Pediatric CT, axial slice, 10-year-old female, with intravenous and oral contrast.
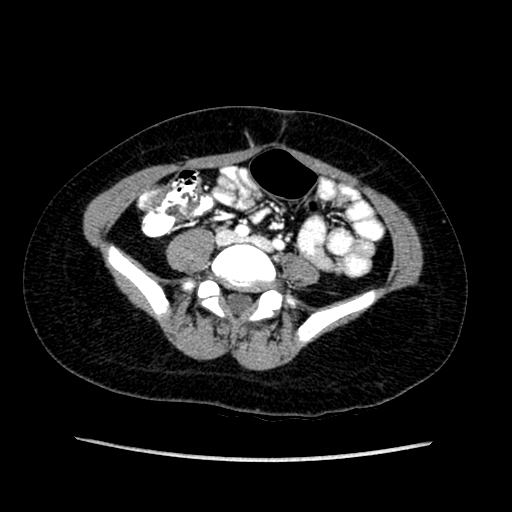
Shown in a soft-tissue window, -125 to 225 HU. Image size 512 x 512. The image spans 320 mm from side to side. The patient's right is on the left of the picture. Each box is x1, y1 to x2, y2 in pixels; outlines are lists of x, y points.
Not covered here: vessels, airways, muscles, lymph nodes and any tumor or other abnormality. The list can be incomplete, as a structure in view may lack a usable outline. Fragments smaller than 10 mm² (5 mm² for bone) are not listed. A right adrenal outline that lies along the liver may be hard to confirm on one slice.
Outlined structures:
Large intestine: outline [185, 168, 195, 169, 200, 175, 201, 194, 195, 208, 185, 219, 163, 235, 156, 237, 147, 235, 142, 230, 142, 214, 136, 206, 139, 196, 151, 186, 166, 181, 176, 172]; outline [271, 147, 286, 149, 317, 173, 318, 180, 313, 194, 318, 201, 318, 208, 314, 212, 307, 211, 301, 199, 287, 200, 268, 193, 251, 177, 247, 169, 248, 161, 257, 153]; about 23.0 cm² on this slice
Small intestine: outline [228, 166, 240, 166, 244, 168, 249, 178, 260, 190, 260, 194, 256, 196, 257, 200, 255, 204, 249, 209, 240, 210, 225, 203, 217, 202, 209, 211, 191, 217, 198, 207, 201, 197, 204, 194, 209, 194, 211, 192, 214, 182, 219, 175, 218, 170]; x1=248 y1=207 x2=271 y2=224; outline [322, 177, 357, 189, 384, 224, 383, 236, 374, 244, 371, 268, 363, 276, 352, 277, 321, 270, 298, 250, 300, 229, 306, 220, 313, 217, 322, 218, 328, 230, 342, 227, 358, 237, 345, 216, 346, 210, 318, 196, 317, 187]; about 28.8 cm² on this slice
Skeleton: outline [111, 247, 115, 248, 126, 259, 160, 287, 167, 301, 166, 310, 164, 312, 157, 314, 138, 287, 110, 263, 108, 259, 109, 250]; outline [206, 280, 211, 280, 217, 284, 219, 289, 219, 293, 217, 295, 218, 305, 223, 312, 222, 316, 204, 306, 202, 302, 205, 298, 202, 298, 198, 295, 198, 289, 200, 284]; outline [236, 244, 246, 244, 264, 253, 273, 266, 275, 271, 274, 277, 269, 281, 256, 279, 249, 285, 238, 286, 232, 284, 226, 278, 217, 275, 212, 269, 212, 263, 223, 250]; outline [268, 290, 274, 290, 281, 296, 280, 306, 277, 309, 273, 309, 273, 313, 269, 317, 263, 317, 255, 320, 251, 319, 250, 317, 258, 308, 259, 299, 261, 295]; outline [368, 292, 373, 292, 374, 295, 373, 300, 368, 305, 336, 319, 322, 328, 309, 339, 300, 339, 298, 334, 299, 328, 313, 314, 347, 303]
Outer skin contour: outline [220, 106, 263, 106, 318, 112, 340, 118, 390, 144, 425, 178, 455, 231, 467, 276, 467, 302, 459, 337, 448, 358, 433, 374, 402, 395, 374, 408, 314, 419, 294, 419, 253, 416, 210, 405, 149, 401, 119, 395, 78, 378, 45, 349, 28, 317, 22, 271, 30, 237, 46, 206, 80, 170, 132, 135, 180, 114]